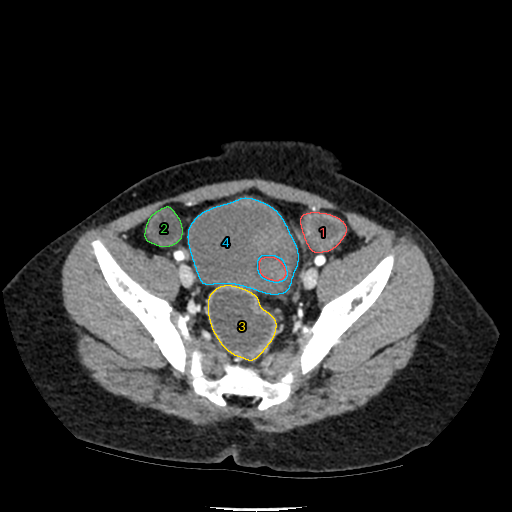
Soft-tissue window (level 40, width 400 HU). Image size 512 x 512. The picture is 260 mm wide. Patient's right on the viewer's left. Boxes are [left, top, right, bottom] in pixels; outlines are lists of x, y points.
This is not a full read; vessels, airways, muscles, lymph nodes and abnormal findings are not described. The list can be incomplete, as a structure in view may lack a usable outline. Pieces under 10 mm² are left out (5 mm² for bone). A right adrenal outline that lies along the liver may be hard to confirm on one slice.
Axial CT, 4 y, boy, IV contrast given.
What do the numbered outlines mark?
1: large intestine
2: small intestine
3: rectum
4: urinary bladder
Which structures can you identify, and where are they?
Small intestine: [144, 206, 182, 246]
Urinary bladder: outline 245,197 276,210 296,245 297,266 289,288 283,293 265,293 234,283 205,284 196,271 187,237 191,223 206,210 with a hole 262,255 274,255 283,261 287,271 283,280 274,282 260,275 257,261
Rectum: outline 224,285 236,286 254,294 260,306 275,320 276,327 271,341 252,360 228,351 212,329 208,315 208,299 216,288
Large intestine: [259, 257, 285, 280]; [300, 212, 346, 252]
Bones: outline 96,240 102,244 133,281 148,293 166,301 171,308 169,320 179,334 185,350 183,371 170,363 138,317 108,285 94,252 92,243; [178, 316, 188, 337]; outline 194,352 200,356 199,362 202,377 209,382 216,382 225,376 227,374 227,366 237,366 244,370 249,370 270,384 280,382 288,373 291,373 292,380 289,384 289,394 283,401 261,410 258,408 263,399 261,396 224,392 221,397 225,404 222,406 218,405 206,396 197,393 194,389 194,378 190,371; outline 388,256 393,258 392,268 383,289 374,302 342,333 328,352 311,369 303,373 301,356 313,335 310,330 325,305 357,285
Skin surface: outline 242,141 296,141 324,152 418,226 489,314 495,327 495,341 478,380 452,418 421,447 381,465 324,473 275,471 230,462 197,464 153,459 95,445 80,438 58,417 36,385 19,351 3,302 3,291 12,277 46,245 142,178 220,146